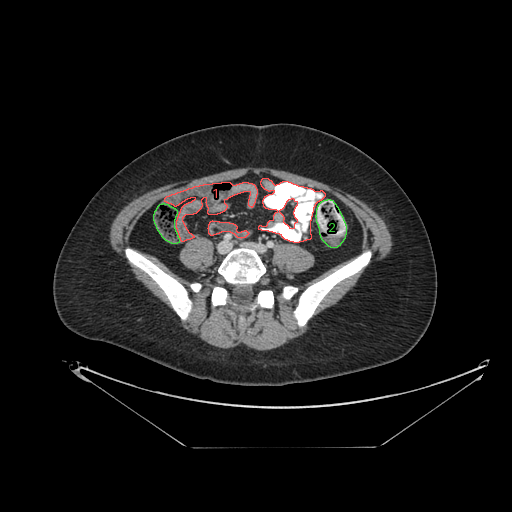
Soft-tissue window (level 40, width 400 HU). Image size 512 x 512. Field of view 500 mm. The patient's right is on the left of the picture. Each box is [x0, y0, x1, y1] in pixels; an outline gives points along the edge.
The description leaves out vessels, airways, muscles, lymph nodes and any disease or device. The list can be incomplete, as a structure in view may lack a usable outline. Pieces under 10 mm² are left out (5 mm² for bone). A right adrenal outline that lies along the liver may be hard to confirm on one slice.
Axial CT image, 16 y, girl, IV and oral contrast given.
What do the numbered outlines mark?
1: small intestine
2: large intestine
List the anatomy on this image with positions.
| Structure | Location |
|---|---|
| Small intestine | outline 221,182 230,182 233,185 242,182 254,184 257,189 257,194 253,206 248,205 250,192 244,191 225,199 224,202 227,207 224,211 217,214 208,214 208,208 205,202 206,198 204,197 201,200 202,206 196,213 186,214 182,218 186,228 194,237 181,241 176,228 176,220 181,207 195,198 188,198 176,206 164,201 164,198 194,186; outline 212,220 233,223 237,226 236,230 238,232 246,230 249,233 245,237 241,238 237,237 229,231 222,231 210,235 208,233 207,228 209,222; outline 262,178 268,178 275,185 282,181 288,181 315,191 322,190 325,193 325,196 313,208 310,221 310,239 293,242 284,239 278,233 258,229 259,225 265,226 269,220 272,220 274,213 277,211 263,206 262,200 264,196 274,191 268,191 261,186 260,181 with a hole 292,198 297,202 293,211 297,221 294,223 294,227 290,228 283,221 284,217 279,211 |
| Large intestine | [153, 203, 179, 243]; [315, 199, 346, 247] |
| Bones | outline 127,249 130,249 149,260 163,272 176,280 184,288 187,298 190,301 190,309 185,318 182,318 178,314 165,292 157,282 147,272 138,267 128,258 126,255; [191, 283, 200, 291]; [212, 287, 227, 305]; [218, 248, 265, 283]; [257, 290, 273, 308]; [284, 286, 297, 298]; outline 366,252 370,253 369,261 358,271 335,284 319,302 306,322 303,325 300,325 294,313 300,302 300,297 302,294 311,285 332,274 |
| Skin surface | outline 280,122 314,128 358,148 392,176 416,209 433,252 437,295 429,325 410,351 384,365 327,379 287,385 230,385 192,377 115,345 82,337 61,321 53,295 54,271 60,251 92,197 117,172 159,144 195,130 224,124 259,126 |